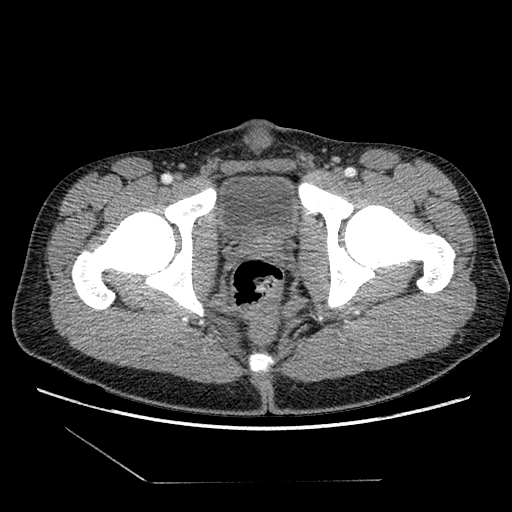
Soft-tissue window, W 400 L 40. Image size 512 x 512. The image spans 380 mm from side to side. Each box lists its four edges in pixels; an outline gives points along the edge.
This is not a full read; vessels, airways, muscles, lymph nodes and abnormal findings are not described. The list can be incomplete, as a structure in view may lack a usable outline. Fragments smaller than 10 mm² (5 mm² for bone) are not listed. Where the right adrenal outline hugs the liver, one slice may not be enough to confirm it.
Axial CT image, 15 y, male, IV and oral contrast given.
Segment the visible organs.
- Urinary bladder: outline (242, 175) (277, 176) (287, 179) (292, 184) (298, 216) (297, 230) (292, 235) (238, 235) (228, 233) (222, 228) (218, 220) (221, 185) (229, 178); about 24.6 cm² on this slice
- Rectum: outline (245, 256) (264, 258) (281, 268) (285, 275) (284, 307) (279, 334) (275, 344) (265, 350) (255, 349) (244, 337) (228, 294) (229, 272) (233, 265); about 23.7 cm² on this slice
- Right femoral head: outline (137, 212) (150, 212) (166, 222) (173, 234) (172, 257) (164, 267) (146, 275) (105, 267) (100, 273) (100, 279) (114, 293) (114, 297) (103, 308) (92, 307) (82, 299) (75, 287) (73, 266) (80, 254) (94, 254) (127, 217); about 28.4 cm² on this slice
- Left proximal femur: outline (371, 205) (390, 210) (422, 235) (439, 236) (446, 241) (455, 256) (451, 276) (445, 286) (437, 291) (423, 291) (418, 286) (417, 281) (424, 275) (424, 262) (421, 259) (369, 267) (351, 255) (345, 241) (346, 227) (357, 212); about 28.5 cm² on this slice
- Other bones: outline (209, 188) (215, 193) (213, 206) (207, 213) (194, 220) (191, 229) (191, 283) (203, 311) (202, 314) (199, 314) (180, 305) (163, 291) (147, 286) (146, 277) (164, 268) (182, 246) (179, 228) (164, 219) (166, 208) (179, 200); outline (255, 354) (262, 354) (269, 358) (269, 361) (262, 369) (254, 370) (250, 365) (251, 358); outline (306, 183) (339, 196) (352, 205) (352, 210) (340, 222) (337, 241) (358, 263) (368, 267) (373, 273) (373, 276) (365, 281) (345, 303) (335, 307) (328, 302) (330, 264) (327, 251) (326, 221) (321, 213) (308, 212) (303, 205) (300, 198) (300, 187)
- Outer skin contour: outline (253, 119) (344, 142) (377, 142) (415, 148) (435, 154) (457, 168) (470, 182) (485, 208) (499, 258) (510, 283) (509, 297) (495, 339) (445, 375) (394, 399) (342, 413) (293, 419) (270, 416) (224, 419) (158, 409) (98, 389) (29, 355) (14, 335) (12, 309) (34, 223) (58, 183) (78, 168) (104, 158) (181, 146)